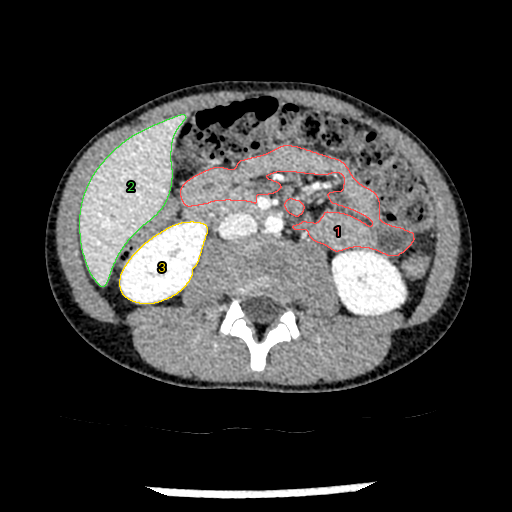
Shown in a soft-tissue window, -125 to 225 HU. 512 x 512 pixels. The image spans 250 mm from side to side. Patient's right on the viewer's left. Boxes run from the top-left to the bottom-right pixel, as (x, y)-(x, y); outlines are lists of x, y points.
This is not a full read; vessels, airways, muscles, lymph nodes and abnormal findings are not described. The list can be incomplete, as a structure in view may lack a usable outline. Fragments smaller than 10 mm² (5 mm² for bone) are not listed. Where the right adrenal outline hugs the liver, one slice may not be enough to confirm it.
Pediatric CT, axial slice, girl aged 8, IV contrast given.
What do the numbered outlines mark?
1: small intestine
2: liver
3: right kidney
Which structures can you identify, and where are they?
Liver: outline (180, 114) (186, 117) (171, 143) (172, 178) (167, 199) (157, 214) (127, 241) (106, 284) (100, 286) (88, 270) (80, 243) (79, 214) (86, 187) (99, 165) (122, 142)
Large intestine: outline (172, 194) (177, 198) (180, 204) (177, 212) (178, 219) (159, 229) (144, 240) (132, 252) (121, 267) (119, 269) (116, 269) (115, 266) (117, 260) (124, 248) (144, 227) (165, 208); outline (258, 95) (275, 96) (357, 122) (380, 133) (424, 180) (433, 204) (433, 222) (426, 229) (415, 231) (384, 221) (379, 195) (353, 175) (345, 159) (290, 142) (243, 157) (233, 167) (222, 165) (222, 159) (217, 157) (178, 171) (174, 169) (174, 139) (193, 112) with a hole (187, 140) (198, 145) (199, 156) (195, 160) (181, 156) (180, 145); (401, 253)-(429, 280)
Right kidney: outline (190, 221) (205, 224) (207, 233) (198, 261) (186, 285) (171, 297) (154, 303) (139, 303) (125, 297) (120, 290) (119, 279) (131, 256) (145, 242) (166, 228)
Small intestine: outline (283, 145) (297, 146) (343, 162) (360, 184) (376, 194) (379, 218) (413, 233) (411, 244) (398, 255) (359, 246) (335, 251) (313, 240) (305, 229) (294, 229) (292, 226) (302, 221) (317, 222) (327, 211) (344, 213) (369, 226) (372, 224) (364, 215) (330, 201) (327, 194) (343, 188) (344, 178) (338, 172) (271, 173) (266, 176) (281, 187) (273, 193) (258, 194) (255, 203) (229, 199) (191, 206) (183, 203) (180, 189) (193, 176) (213, 167) (233, 169) (240, 160) (265, 154); (284, 198)-(304, 216)
Gallbladder: (182, 142)-(197, 159)
Duodenum: outline (220, 202) (242, 202) (265, 211) (276, 209) (277, 215) (268, 216) (265, 219) (263, 227) (260, 229) (255, 218) (250, 213) (245, 211) (230, 211) (222, 219) (216, 231) (213, 231) (205, 222) (199, 219) (185, 219) (183, 216) (183, 208) (185, 207) (193, 208)
Left kidney: outline (354, 249) (376, 252) (398, 268) (407, 285) (407, 297) (401, 307) (382, 315) (358, 316) (343, 304) (334, 284) (331, 262) (336, 255)
Bones: outline (235, 300) (243, 313) (241, 318) (252, 331) (252, 338) (258, 344) (262, 343) (266, 339) (268, 333) (281, 322) (280, 318) (286, 312) (290, 311) (294, 315) (295, 324) (299, 334) (295, 338) (291, 336) (289, 341) (282, 341) (274, 344) (266, 354) (265, 365) (262, 370) (258, 371) (251, 368) (250, 351) (247, 344) (241, 338) (229, 333) (225, 334) (221, 331) (221, 326) (226, 314)
Skin surface: outline (226, 81) (302, 82) (341, 91) (397, 120) (417, 136) (443, 166) (467, 217) (471, 269) (457, 315) (444, 334) (419, 357) (384, 377) (335, 391) (287, 393) (194, 388) (159, 381) (114, 362) (92, 347) (68, 322) (50, 286) (45, 252) (48, 214) (66, 168) (93, 136) (134, 108) (175, 90)